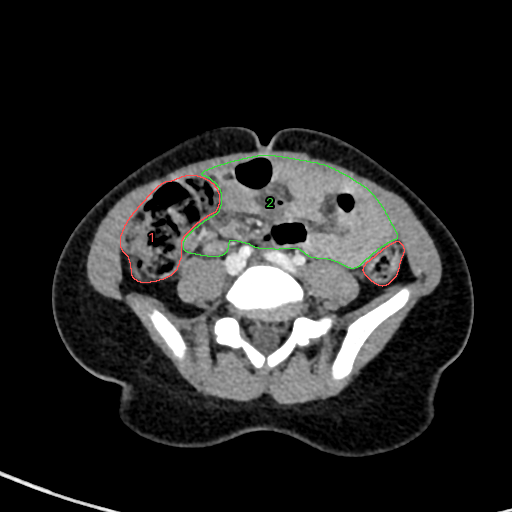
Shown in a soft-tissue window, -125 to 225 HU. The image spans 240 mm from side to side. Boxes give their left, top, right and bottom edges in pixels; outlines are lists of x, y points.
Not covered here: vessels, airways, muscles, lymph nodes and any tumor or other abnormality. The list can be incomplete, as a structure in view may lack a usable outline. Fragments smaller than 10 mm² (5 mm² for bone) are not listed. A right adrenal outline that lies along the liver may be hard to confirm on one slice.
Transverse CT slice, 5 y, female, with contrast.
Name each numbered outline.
1: large intestine
2: small intestine
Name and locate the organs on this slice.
Large intestine: outline (185, 175) (197, 175) (213, 183) (219, 193) (218, 207) (183, 237) (181, 258) (171, 275) (156, 281) (137, 281) (132, 277) (128, 257) (120, 247) (124, 225) (158, 185); left=362, top=241, right=404, bottom=286
Small intestine: outline (257, 155) (317, 162) (349, 176) (375, 196) (397, 238) (354, 268) (330, 259) (310, 257) (297, 248) (258, 248) (236, 240) (230, 240) (227, 251) (219, 256) (185, 251) (185, 237) (215, 214) (221, 204) (219, 188) (201, 173) (220, 164)
Bones: outline (155, 311) (160, 313) (179, 334) (185, 347) (181, 357) (174, 353) (155, 327) (151, 318); outline (226, 317) (233, 318) (237, 322) (239, 336) (241, 339) (263, 356) (264, 361) (260, 367) (257, 367) (253, 364) (248, 357) (247, 353) (241, 346) (233, 347) (227, 344) (219, 343) (217, 341) (217, 334) (215, 332) (216, 322); left=227, top=266, right=301, bottom=309; outline (300, 317) (304, 317) (316, 322) (319, 322) (324, 319) (329, 319) (330, 324) (324, 333) (317, 337) (309, 338) (308, 342) (304, 345) (296, 343) (290, 352) (282, 360) (275, 365) (270, 366) (268, 364) (268, 357) (287, 341) (292, 333) (294, 322) (296, 319); outline (403, 289) (408, 292) (408, 297) (405, 303) (372, 330) (359, 348) (350, 371) (341, 378) (335, 378) (332, 368) (347, 335) (348, 328) (356, 320) (386, 302)
Skin surface: outline (228, 126) (244, 128) (262, 136) (290, 128) (306, 128) (351, 144) (411, 189) (440, 219) (457, 243) (466, 262) (473, 291) (471, 329) (463, 349) (441, 380) (429, 424) (407, 444) (380, 454) (346, 457) (270, 432) (251, 433) (199, 448) (156, 443) (137, 434) (125, 423) (112, 388) (79, 364) (62, 341) (52, 309) (52, 284) (62, 250) (78, 223) (109, 190) (150, 159) (195, 134)